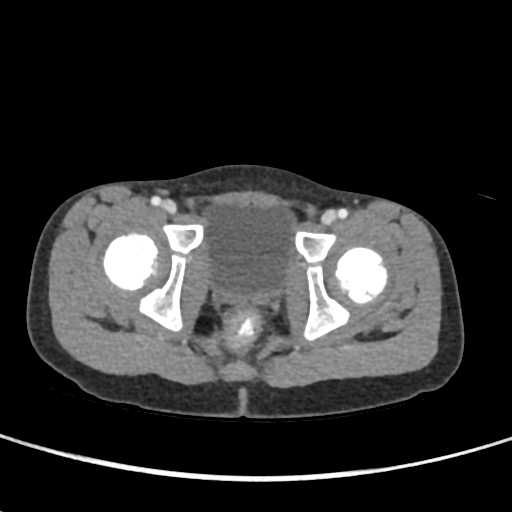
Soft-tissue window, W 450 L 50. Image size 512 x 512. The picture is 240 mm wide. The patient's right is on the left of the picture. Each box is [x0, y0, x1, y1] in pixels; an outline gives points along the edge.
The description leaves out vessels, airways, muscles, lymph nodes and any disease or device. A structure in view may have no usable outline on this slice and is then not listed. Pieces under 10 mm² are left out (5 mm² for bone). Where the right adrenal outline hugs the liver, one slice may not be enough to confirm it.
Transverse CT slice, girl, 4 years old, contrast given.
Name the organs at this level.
Urinary bladder, rectum, right proximal femur and left proximal femur.
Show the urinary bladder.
Outline 218,204 282,207 290,212 293,228 288,266 278,289 265,295 246,296 226,293 213,285 205,220 209,210.
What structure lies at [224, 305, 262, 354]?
Rectum.
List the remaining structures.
- Right proximal femur: [104, 234, 158, 289]
- Left proximal femur: [336, 248, 385, 302]
- Other bones: outline 173,255 185,259 185,268 183,271 179,297 181,327 176,331 163,326 141,312 139,309 142,298 156,289 161,289 167,282 170,276; [163, 224, 202, 253]; [239, 318, 252, 335]; [295, 231, 335, 262]; outline 315,266 321,267 322,281 326,294 344,308 349,315 344,324 310,340 304,335 310,311 307,271 308,268
- Outer skin contour: outline 235,164 279,168 333,188 385,198 413,210 433,226 451,258 463,319 461,359 444,384 401,405 356,415 304,421 215,421 165,416 105,403 80,389 41,358 27,328 28,286 38,240 57,208 79,192 102,184 173,178